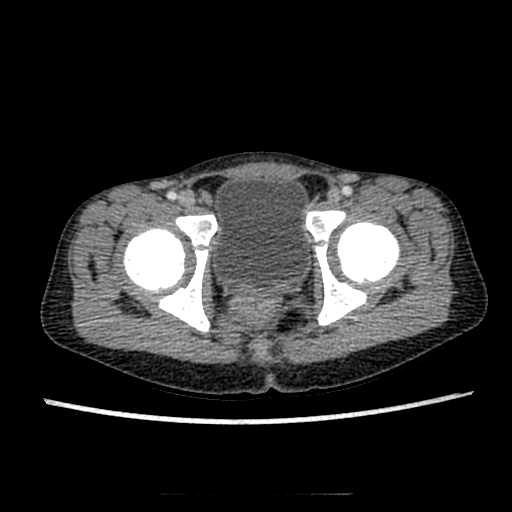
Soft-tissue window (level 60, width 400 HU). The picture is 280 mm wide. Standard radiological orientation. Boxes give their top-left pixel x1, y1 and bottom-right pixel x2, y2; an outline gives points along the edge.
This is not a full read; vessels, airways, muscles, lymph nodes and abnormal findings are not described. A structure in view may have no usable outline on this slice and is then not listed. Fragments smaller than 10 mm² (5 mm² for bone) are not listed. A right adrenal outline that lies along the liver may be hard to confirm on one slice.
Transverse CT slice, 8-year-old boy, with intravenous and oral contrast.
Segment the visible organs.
Head of the right femur: outline [152, 230, 162, 230, 174, 236, 183, 251, 183, 270, 179, 278, 168, 287, 157, 289, 150, 289, 134, 281, 128, 274, 124, 260, 126, 251, 133, 239]; area 8.4 cm²
Bladder: outline [229, 180, 294, 180, 302, 187, 307, 196, 302, 224, 310, 251, 307, 276, 302, 282, 253, 289, 227, 287, 220, 282, 213, 260, 214, 243, 221, 225, 215, 210, 215, 196]; area 28.6 cm²
Rectum: x1=234 y1=293 x2=280 y2=328; area 3.9 cm²
Head of the left femur: outline [359, 222, 378, 224, 391, 232, 397, 240, 399, 253, 395, 264, 388, 273, 374, 281, 355, 281, 348, 277, 340, 267, 338, 258, 340, 237, 350, 226]; area 8.9 cm²
Remaining bones: outline [197, 249, 200, 251, 207, 250, 208, 254, 201, 284, 203, 310, 209, 322, 207, 331, 202, 331, 189, 325, 159, 306, 159, 301, 163, 297, 172, 294, 180, 288, 187, 287, 196, 268, 195, 251]; x1=175 y1=214 x2=217 y2=246; x1=305 y1=210 x2=345 y2=241; outline [325, 243, 327, 244, 327, 264, 333, 276, 339, 282, 346, 283, 354, 289, 366, 293, 366, 298, 365, 303, 349, 311, 342, 317, 326, 325, 321, 325, 318, 318, 323, 306, 324, 287, 315, 247, 322, 246]
Body surface (skin): outline [254, 151, 284, 152, 352, 170, 406, 176, 439, 189, 453, 203, 463, 221, 485, 284, 487, 304, 481, 320, 460, 336, 386, 373, 336, 389, 304, 393, 206, 395, 171, 389, 77, 355, 47, 335, 41, 320, 41, 304, 52, 261, 67, 221, 84, 201, 112, 186, 164, 176, 218, 156]